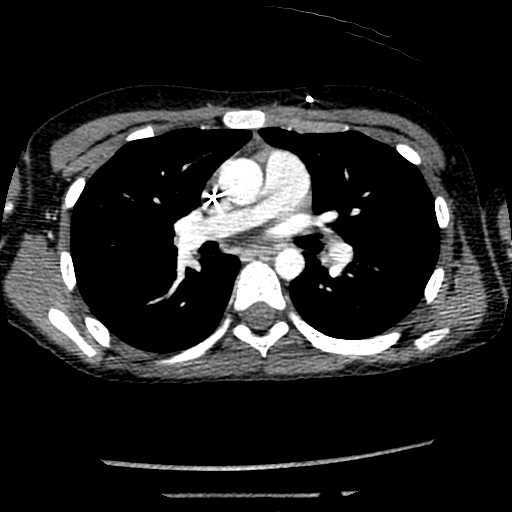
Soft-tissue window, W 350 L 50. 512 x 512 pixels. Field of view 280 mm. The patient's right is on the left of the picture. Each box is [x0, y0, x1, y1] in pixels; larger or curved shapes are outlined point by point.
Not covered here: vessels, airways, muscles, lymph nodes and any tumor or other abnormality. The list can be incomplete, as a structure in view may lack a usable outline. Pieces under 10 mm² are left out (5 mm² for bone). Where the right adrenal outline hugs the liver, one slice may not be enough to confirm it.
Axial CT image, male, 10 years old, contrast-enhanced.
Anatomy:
[{"structure": "right lung", "location": ["outline 187,128 245,130 250,136 208,177 197,204 172,224 172,244 176,249 175,278 165,297 169,297 184,280 187,268 198,273 202,270 200,260 204,256 200,250 207,242 214,242 220,254 234,256 239,267 221,316 207,336 184,348 147,350 120,338 99,319 84,298 72,260 72,215 86,184 123,146"]},
{"structure": "spinal canal", "location": ["[244, 303, 274, 329]"]},
{"structure": "esophagus", "location": ["[246, 251, 268, 260]"]},
{"structure": "left lung", "location": ["outline 266,128 297,134 358,132 392,148 420,173 433,200 439,239 437,258 417,302 391,326 358,339 334,337 311,325 294,305 290,286 306,268 304,253 307,250 297,243 299,238 313,235 318,239 320,248 314,255 331,278 343,274 352,278 354,275 346,269 351,263 358,262 353,246 330,226 341,213 337,209 315,212 312,178 305,163 289,149 266,141 261,134 with a hole 352,206 361,209 354,217 348,214"]},
{"structure": "bones", "location": ["outline 53,308 61,311 64,314 80,337 95,351 93,355 90,356 85,353 69,336 50,321 48,315 50,310", "[60, 253, 74, 287]", "[65, 179, 83, 206]", "[86, 318, 108, 345]", "[129, 126, 153, 139]", "[224, 111, 264, 128]", "outline 279,322 285,323 287,326 287,331 267,348 264,355 262,355 257,348 248,342 244,341 234,333 234,330 237,326 243,325 249,330 250,334 253,337 265,337 270,333 272,327", "[235, 262, 284, 309]", "outline 294,316 298,317 308,326 321,334 339,340 369,340 385,335 395,335 396,338 389,346 375,353 357,355 336,353 321,349 314,345 296,326 293,320", "[397, 145, 419, 163]", "[416, 329, 446, 347]", "outline 438,269 442,271 443,278 435,296 431,300 428,300 426,298 425,289 430,278", "[435, 198, 448, 226]"]},
{"structure": "skin surface", "location": ["outline 141,84 228,91 353,84 395,92 428,109 461,144 479,186 498,194 510,211 510,299 496,333 479,347 415,367 375,375 288,381 119,382 79,371 43,348 13,324 1,299 1,210 16,166 35,131 57,113 97,94"]}]